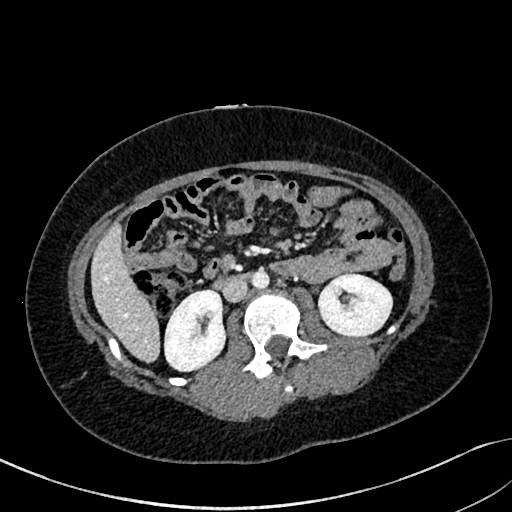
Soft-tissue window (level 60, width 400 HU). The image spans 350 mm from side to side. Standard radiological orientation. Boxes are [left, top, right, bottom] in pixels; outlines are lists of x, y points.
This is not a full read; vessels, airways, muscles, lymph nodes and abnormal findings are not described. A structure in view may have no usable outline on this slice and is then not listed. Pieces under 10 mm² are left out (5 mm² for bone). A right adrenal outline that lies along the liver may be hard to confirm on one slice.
Axial CT, girl aged 10, contrast given.
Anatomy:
- Liver: outline 117,223 121,226 120,253 123,266 130,281 151,309 159,328 159,352 157,358 149,363 133,355 112,332 99,315 92,295 94,253 105,235
- Small bowel: outline 262,171 276,173 283,183 296,180 302,194 311,185 341,186 355,191 324,209 321,218 307,227 299,223 295,209 284,200 279,198 273,202 266,196 260,196 253,209 253,230 247,234 228,235 224,231 225,221 240,218 244,212 240,196 235,191 220,187 202,199 209,212 208,226 187,217 170,219 164,215 139,249 141,253 161,249 167,229 185,231 189,235 185,248 197,257 195,271 186,272 167,266 143,267 128,272 122,252 123,232 133,210 207,176 227,178 241,173 247,177; [202, 256, 221, 279]; outline 355,197 370,200 383,219 384,224 375,232 393,245 393,260 390,263 372,269 339,272 320,284 308,283 295,275 282,275 269,266 278,260 303,254 317,254 325,248 339,246 340,228 334,223 334,218 343,203
- Large bowel: [132, 269, 189, 318]; [387, 223, 406, 281]
- Right kidney: outline 201,290 212,290 221,297 225,343 217,356 207,364 194,370 179,371 167,362 164,354 166,326 178,305 190,294
- Duodenum: outline 245,272 252,272 252,274 246,279 230,279 219,289 215,289 212,286 214,281 219,278
- Vertebral canal: [265, 334, 291, 357]
- Left kidney: outline 346,273 367,276 385,286 391,293 393,304 386,321 370,334 341,335 331,330 320,315 318,307 320,293 332,279
- Bone: [109, 339, 120, 358]; [170, 378, 185, 385]; outline 266,294 280,296 290,301 299,313 296,328 297,336 309,344 324,344 326,348 314,352 306,358 301,358 295,354 289,355 288,349 292,339 280,333 273,333 264,344 264,350 270,356 266,363 270,366 271,371 260,378 251,370 244,369 255,356 255,348 245,331 244,321 248,306; [286, 386, 291, 391]; [390, 328, 393, 331]
- Body surface (skin): outline 230,104 283,106 337,118 367,132 420,169 454,202 479,244 491,284 491,315 483,345 462,379 437,402 403,421 367,435 315,445 264,463 213,462 184,466 159,463 118,449 92,435 58,402 38,367 30,343 25,307 28,271 42,232 58,202 98,156 128,136 167,118